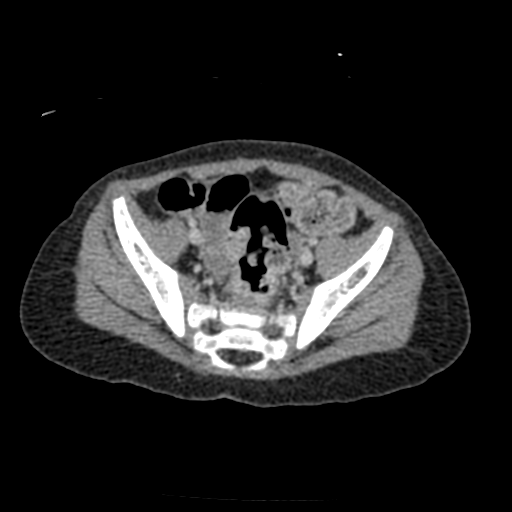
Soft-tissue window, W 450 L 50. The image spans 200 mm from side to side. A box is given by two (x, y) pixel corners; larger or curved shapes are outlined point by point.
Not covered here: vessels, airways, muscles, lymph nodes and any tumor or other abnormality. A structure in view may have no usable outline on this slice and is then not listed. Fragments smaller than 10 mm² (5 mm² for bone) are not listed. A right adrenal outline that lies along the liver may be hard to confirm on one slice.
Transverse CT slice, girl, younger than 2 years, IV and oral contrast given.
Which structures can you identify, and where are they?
| Organ or tissue | Where |
|---|---|
| Small bowel | outline (228, 172) (248, 174) (252, 188) (237, 202) (229, 214) (224, 238) (220, 244) (207, 243) (196, 217) (166, 212) (156, 202) (156, 188) (168, 176) (181, 174) (191, 179) (203, 180) |
| Large bowel | outline (285, 180) (348, 196) (356, 208) (354, 222) (345, 231) (320, 236) (307, 235) (292, 226) (291, 259) (287, 268) (277, 276) (275, 294) (262, 305) (241, 303) (229, 291) (231, 265) (226, 253) (226, 236) (230, 217) (248, 194) |
| Bone | outline (120, 197) (123, 197) (133, 224) (148, 247) (177, 274) (178, 287) (183, 301) (184, 334) (181, 336) (178, 336) (162, 317) (149, 290) (123, 250) (113, 213) (113, 201); (187, 303)-(217, 327); outline (220, 310) (235, 310) (264, 318) (261, 325) (255, 329) (269, 341) (284, 340) (287, 347) (283, 356) (277, 359) (270, 357) (261, 369) (249, 369) (264, 359) (264, 354) (261, 351) (238, 347) (219, 347) (215, 350) (216, 355) (232, 366) (232, 368) (223, 368) (213, 364) (208, 353) (195, 348) (194, 336) (199, 331) (207, 336) (215, 336) (229, 328) (230, 326) (221, 320); (277, 315)-(295, 336); outline (386, 226) (393, 232) (391, 242) (375, 275) (319, 334) (303, 347) (298, 348) (296, 344) (299, 328) (314, 289) (354, 264) (371, 247) |
| Body surface (skin) | outline (230, 139) (293, 141) (325, 148) (351, 160) (402, 198) (450, 262) (467, 299) (469, 334) (455, 360) (417, 385) (376, 397) (322, 405) (265, 407) (226, 400) (183, 399) (95, 379) (66, 369) (41, 354) (29, 341) (22, 326) (22, 291) (40, 247) (80, 196) (101, 177) (122, 166) (197, 144) |